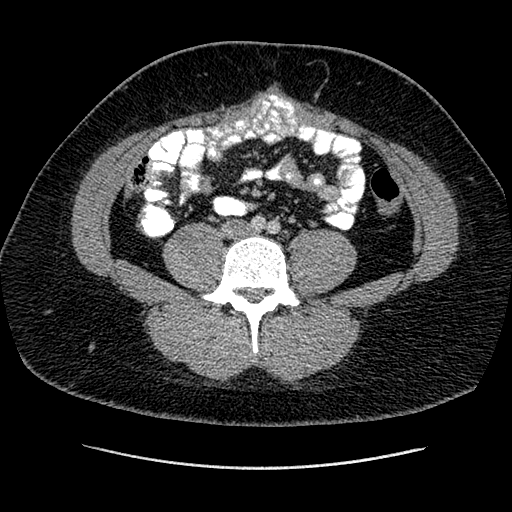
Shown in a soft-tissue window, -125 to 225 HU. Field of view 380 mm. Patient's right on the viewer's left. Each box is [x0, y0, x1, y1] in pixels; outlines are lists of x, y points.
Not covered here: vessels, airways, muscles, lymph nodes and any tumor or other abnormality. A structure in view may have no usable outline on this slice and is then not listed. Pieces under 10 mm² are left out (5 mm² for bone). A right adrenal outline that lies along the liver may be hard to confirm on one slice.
Transverse CT slice, girl aged 14, IV and oral contrast given.
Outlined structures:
The large intestine is at [124, 155, 151, 197]; [369, 166, 403, 217]; 11.0 cm². Small intestine at outline 268,94 281,96 303,122 345,134 361,145 366,188 353,224 347,229 328,226 321,217 326,203 323,198 280,179 259,176 239,181 243,169 265,168 283,154 290,155 305,173 334,174 337,165 334,158 315,155 308,151 301,139 287,136 271,143 243,144 225,149 217,161 203,165 203,174 211,180 209,192 204,196 187,198 176,207 172,230 160,236 143,233 140,230 141,196 155,173 148,147 177,126 215,126; [212, 194, 260, 216]; 83.8 cm². Bones: outline 253,237 266,239 279,247 286,265 287,286 298,302 296,305 279,302 272,310 261,315 257,327 258,350 255,353 246,313 235,309 228,301 219,304 204,298 220,284 225,255 229,249 234,244 with a hole 244,286 253,290 261,286 272,287 276,291 259,303 251,304 231,290. The skin surface is at outline 228,40 333,46 384,62 424,88 445,109 487,164 501,187 510,219 510,293 491,354 479,379 467,394 432,409 374,421 291,427 213,425 143,415 74,397 47,384 27,367 16,344 1,293 0,248 38,173 80,121 136,71 178,50.